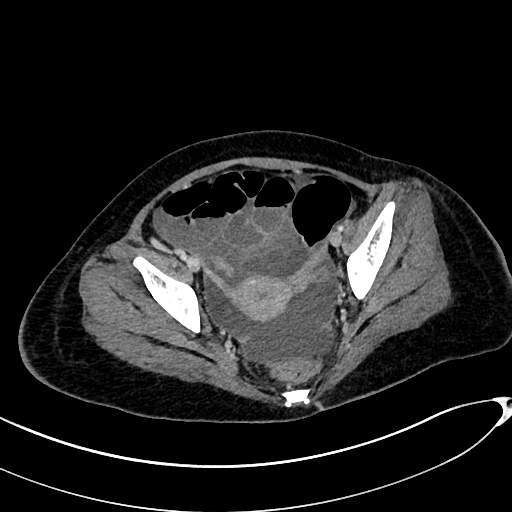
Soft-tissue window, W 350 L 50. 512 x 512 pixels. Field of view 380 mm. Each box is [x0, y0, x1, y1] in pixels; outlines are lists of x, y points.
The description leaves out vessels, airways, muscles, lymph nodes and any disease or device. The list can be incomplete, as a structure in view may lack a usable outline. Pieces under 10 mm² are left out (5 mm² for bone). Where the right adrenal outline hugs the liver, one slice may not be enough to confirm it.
Transverse CT slice, 15-year-old female, contrast given.
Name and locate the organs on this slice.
[{"structure": "small intestine", "location": ["outline 239,168 278,172 295,179 296,190 288,206 288,219 296,247 293,255 279,265 242,271 228,277 210,260 163,240 152,226 152,216 158,204 173,190 212,174"]},
{"structure": "large intestine", "location": ["outline 313,172 326,172 343,180 352,193 355,208 347,217 336,223 321,243 309,248 301,241 291,223 290,204 302,179"]},
{"structure": "rectum", "location": ["[268, 357, 323, 383]"]},
{"structure": "uterus and cervix", "location": ["[230, 275, 293, 321]"]},
{"structure": "gonad (ovary)", "location": ["[308, 265, 329, 283]"]},
{"structure": "bones", "location": ["outline 138,256 141,256 167,276 188,285 194,291 198,302 200,320 200,330 198,332 183,325 155,300 146,286 141,272 133,263", "[283, 390, 309, 406]", "outline 389,202 393,202 394,210 388,248 372,284 366,294 359,299 353,292 349,282 347,261 350,255 365,239 378,216"]},
{"structure": "skin surface", "location": ["outline 260,130 299,132 334,140 373,156 415,166 455,191 481,219 510,265 510,341 492,351 440,363 362,399 284,423 151,419 81,401 36,378 20,354 18,336 22,318 43,280 98,213 134,178 166,155 203,140"]}]